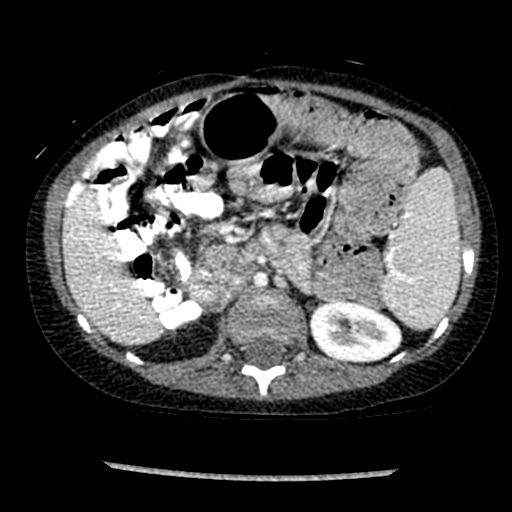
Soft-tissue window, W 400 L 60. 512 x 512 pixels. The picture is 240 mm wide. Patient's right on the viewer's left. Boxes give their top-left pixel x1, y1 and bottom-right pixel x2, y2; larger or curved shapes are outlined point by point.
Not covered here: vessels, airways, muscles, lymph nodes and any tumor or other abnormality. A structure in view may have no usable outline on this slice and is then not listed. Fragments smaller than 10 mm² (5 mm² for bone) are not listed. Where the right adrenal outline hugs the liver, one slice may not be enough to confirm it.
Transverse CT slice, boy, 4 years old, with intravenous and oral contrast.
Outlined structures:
The small bowel is at outline [207, 94, 213, 96, 197, 117, 194, 138, 197, 148, 221, 168, 215, 174, 210, 191, 221, 198, 223, 211, 212, 219, 185, 216, 185, 230, 172, 235, 171, 241, 182, 249, 191, 265, 188, 277, 195, 273, 205, 284, 223, 285, 236, 274, 257, 266, 249, 275, 241, 273, 236, 276, 216, 307, 205, 309, 196, 303, 202, 312, 199, 316, 167, 329, 144, 287, 124, 263, 104, 214, 98, 186, 88, 181, 81, 184, 63, 211, 64, 197, 79, 170, 113, 137, 157, 112]; outline [276, 144, 334, 150, 348, 157, 337, 181, 331, 223, 324, 238, 312, 249, 310, 294, 290, 281, 265, 256, 264, 246, 257, 236, 270, 224, 293, 228, 306, 197, 302, 193, 294, 193, 283, 203, 266, 204, 246, 199, 228, 188, 228, 164, 253, 163, 263, 158]. The liver is at outline [88, 184, 97, 192, 103, 217, 122, 263, 142, 289, 162, 325, 161, 333, 153, 339, 134, 345, 111, 339, 92, 323, 72, 295, 63, 257, 64, 221, 76, 194]. Duodenum: outline [251, 240, 257, 240, 262, 247, 262, 251, 255, 257, 251, 265, 232, 273, 227, 280, 223, 282, 208, 281, 200, 277, 197, 270, 197, 262, 205, 249, 215, 244, 222, 244, 242, 250]. The stomach is at outline [237, 90, 251, 92, 264, 98, 272, 107, 279, 123, 271, 147, 257, 159, 248, 162, 228, 162, 211, 156, 205, 150, 199, 133, 200, 120, 206, 108]. Vertebral canal: outline [269, 340, 281, 346, 282, 358, 280, 361, 269, 366, 259, 366, 252, 363, 246, 358, 245, 351, 248, 346, 259, 341]. The large bowel is at outline [264, 86, 293, 87, 319, 96, 374, 106, 397, 118, 410, 131, 419, 155, 417, 171, 387, 233, 374, 235, 371, 239, 382, 264, 380, 291, 383, 307, 350, 298, 326, 300, 315, 293, 316, 256, 330, 233, 341, 185, 354, 156, 342, 147, 322, 147, 280, 139, 282, 126, 278, 112, 265, 96, 247, 89]. The left kidney is at outline [331, 303, 360, 304, 381, 312, 399, 328, 398, 343, 384, 357, 372, 361, 347, 362, 333, 357, 320, 347, 311, 331, 315, 312, 321, 306]. Spleen at outline [434, 167, 445, 169, 451, 180, 458, 230, 459, 273, 455, 296, 447, 313, 431, 327, 420, 329, 406, 325, 392, 313, 384, 300, 384, 284, 396, 226, 406, 200, 415, 180]. Bone: x1=78 y1=315 x2=90 y2=331; x1=127 y1=353 x2=140 y2=363; outline [245, 365, 251, 365, 263, 371, 268, 370, 274, 366, 283, 366, 285, 370, 282, 374, 277, 375, 270, 380, 267, 385, 265, 394, 262, 394, 260, 392, 257, 380, 252, 375, 247, 375, 242, 372, 242, 369]; x1=390 y1=354 x2=402 y2=363; x1=434 y1=318 x2=447 y2=337; x1=463 y1=250 x2=473 y2=273. The body surface (skin) is at outline [281, 64, 314, 66, 369, 78, 435, 111, 461, 137, 486, 184, 497, 227, 497, 288, 491, 315, 480, 340, 464, 363, 430, 391, 370, 409, 332, 415, 230, 415, 179, 411, 129, 403, 99, 391, 76, 375, 55, 353, 42, 333, 32, 307, 26, 274, 26, 226, 40, 184, 57, 159, 84, 131, 118, 106, 154, 86, 193, 74, 246, 74].